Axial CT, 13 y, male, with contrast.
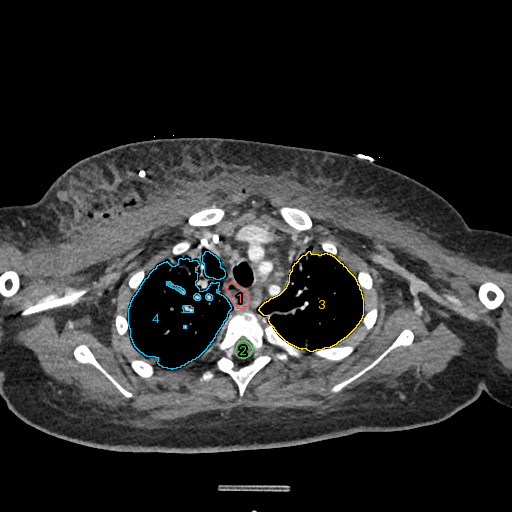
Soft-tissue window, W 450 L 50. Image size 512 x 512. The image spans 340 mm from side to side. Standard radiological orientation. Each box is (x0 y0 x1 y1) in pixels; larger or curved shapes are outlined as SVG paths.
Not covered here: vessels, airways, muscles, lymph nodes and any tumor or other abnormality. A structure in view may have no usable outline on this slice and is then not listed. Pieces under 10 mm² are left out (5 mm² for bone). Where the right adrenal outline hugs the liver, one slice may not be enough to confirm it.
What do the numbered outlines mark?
1: esophagus
2: spinal canal
3: left lung
4: right lung
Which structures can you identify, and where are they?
Right lung: outline M179 258L197 260L195 284L199 290H205L211 282H219L216 291L227 299L231 309L207 348L195 359L171 369L162 367L157 363V357L146 356L134 346L128 325V308L144 279L157 265L167 261L174 266Z with a hole M167 281L185 292L183 294L167 285Z with a hole M184 305H189L193 311L184 312Z; (202 251 225 279); 35.7 cm². Esophagus: (226 282 250 308); 1.9 cm². Spinal canal at (235 340 252 358). Left lung: outline M308 251L334 256L355 277L363 298V315L356 327L336 344L313 351L285 341L269 323V316L258 310L286 287L292 266Z; 30.8 cm². The bones are at (0 271 19 296); outline M81 345H84L91 352L95 360L108 375L122 388L131 394L129 397L124 395L112 381L93 364L89 362L84 363L76 359L74 355V350Z; (116 315 127 334); (129 271 144 287); (132 360 152 377); (173 243 188 253); (189 208 223 226); (204 373 211 379); outline M261 356H267L269 360L251 377L241 394L239 386L236 381L229 373L223 371L218 365V362L223 357L226 358L230 360L233 364L231 369L234 372H237L242 368L250 366L256 359Z; outline M246 313L252 314L261 328V345L257 348L244 335H241L232 345L223 349L220 345L226 336L230 320L237 315H243Z; outline M269 326L285 343L296 351V355L291 354L282 345L273 343L268 339L265 329Z; (281 208 311 230); (317 346 352 360); (322 243 336 253); outline M406 329H408L413 334V339L409 345L396 346L388 351L373 366L340 389L337 391L333 389L338 384L352 378L371 365L393 344L399 335Z; (358 272 372 289); (364 309 376 328); (479 282 504 308). Skin surface: outline M164 138H227L366 156L429 188L471 226L510 235V406L484 396L441 421L420 427L360 431L298 445L209 453L101 449L50 435L19 418L0 396L1 207L35 202L69 168L94 154L125 144Z.